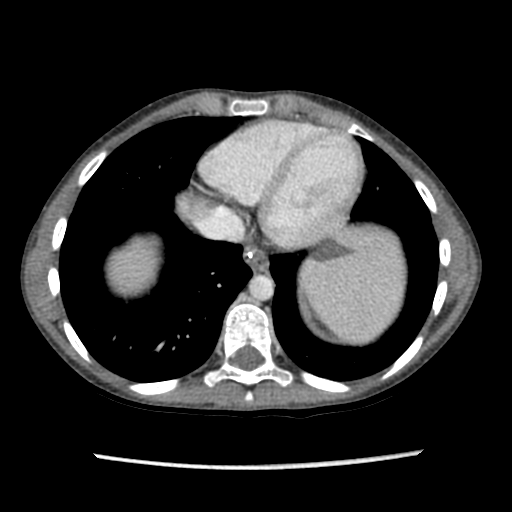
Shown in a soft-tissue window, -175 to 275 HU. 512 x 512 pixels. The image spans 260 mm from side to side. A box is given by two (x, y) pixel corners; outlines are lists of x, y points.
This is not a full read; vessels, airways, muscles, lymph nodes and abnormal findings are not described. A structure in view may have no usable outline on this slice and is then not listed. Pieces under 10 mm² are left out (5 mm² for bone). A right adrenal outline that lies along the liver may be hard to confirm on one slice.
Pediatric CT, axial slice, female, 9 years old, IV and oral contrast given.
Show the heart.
Outline (258, 118) (280, 118) (337, 128) (354, 137) (359, 146) (365, 164) (365, 177) (359, 193) (341, 224) (311, 245) (290, 251) (276, 247) (261, 232) (252, 207) (210, 188) (196, 172) (199, 159) (209, 147).
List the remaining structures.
- Right lung: outline (188, 116) (238, 116) (241, 119) (203, 151) (188, 183) (173, 196) (172, 211) (193, 234) (207, 240) (240, 245) (241, 257) (251, 270) (251, 276) (225, 311) (217, 341) (202, 364) (179, 377) (134, 381) (96, 360) (72, 326) (60, 291) (60, 249) (80, 192) (106, 158) (136, 134) (162, 122) with a hole (143, 229) (153, 229) (163, 237) (165, 264) (159, 282) (148, 296) (125, 303) (107, 291) (101, 266) (112, 246) (132, 232)
- Liver: outline (154, 235) (160, 239) (160, 258) (153, 280) (144, 290) (138, 293) (128, 296) (118, 294) (111, 287) (107, 276) (110, 255) (114, 250) (136, 236); outline (185, 190) (192, 190) (205, 194) (213, 198) (216, 201) (216, 205) (209, 212) (201, 217) (193, 220) (183, 219) (176, 213) (175, 203) (177, 196); outline (356, 224) (374, 224) (388, 228) (399, 237) (400, 247) (382, 246) (350, 248) (336, 241) (335, 235) (339, 230) (345, 226)
- Vertebral canal: outline (246, 345) (254, 347) (261, 355) (261, 361) (259, 365) (252, 369) (244, 369) (234, 363) (234, 353) (238, 349)
- Esophagus: outline (248, 244) (257, 245) (264, 251) (268, 261) (268, 266) (265, 270) (256, 272) (245, 260) (244, 251) (245, 246)
- Left lung: outline (359, 138) (383, 150) (415, 186) (431, 216) (438, 241) (439, 264) (429, 313) (408, 347) (376, 373) (337, 381) (302, 369) (283, 350) (272, 320) (275, 283) (269, 260) (276, 253) (292, 253) (301, 258) (296, 273) (299, 313) (308, 329) (326, 342) (364, 346) (376, 341) (395, 321) (404, 304) (407, 261) (400, 238) (393, 230) (372, 221) (352, 219) (352, 210) (366, 173)
- Spleen: outline (378, 249) (397, 249) (402, 253) (404, 280) (398, 309) (390, 323) (371, 339) (342, 341) (319, 318) (306, 297) (299, 279) (302, 266) (308, 260) (328, 260) (359, 250)
- Bone: (48, 268)-(59, 295); (52, 218)-(66, 248); (64, 323)-(88, 360); (79, 152)-(105, 184); outline (169, 380) (176, 380) (175, 386) (169, 391) (160, 394) (142, 394) (131, 388) (131, 386) (137, 384) (147, 384); outline (240, 304) (254, 305) (266, 315) (271, 340) (269, 345) (271, 361) (275, 366) (291, 375) (291, 380) (284, 386) (277, 384) (271, 378) (264, 378) (254, 383) (244, 383) (227, 377) (214, 381) (211, 386) (205, 382) (204, 379) (209, 373) (220, 371) (226, 362) (241, 370) (251, 371) (266, 361) (266, 358) (256, 347) (247, 347) (244, 344) (226, 357) (224, 345) (226, 320) (230, 311); outline (235, 100) (239, 100) (242, 102) (263, 100) (267, 104) (267, 108) (263, 113) (259, 114) (235, 114) (230, 109) (232, 103); outline (305, 373) (333, 382) (337, 382) (346, 386) (347, 389) (342, 392) (330, 392) (319, 389) (306, 382) (303, 376); (348, 124)-(377, 141); outline (419, 337) (422, 339) (422, 341) (416, 353) (403, 366) (385, 378) (384, 375) (393, 367) (396, 361); (416, 181)-(436, 211); (433, 282)-(447, 313); (440, 239)-(450, 265)
- Body surface (skin): outline (200, 88) (298, 90) (343, 102) (374, 120) (409, 147) (449, 192) (465, 216) (478, 245) (481, 260) (479, 284) (467, 313) (453, 334) (407, 378) (371, 397) (314, 409) (211, 411) (162, 407) (125, 399) (92, 384) (77, 373) (40, 332) (22, 294) (21, 263) (28, 236) (47, 199) (74, 162) (115, 126) (156, 100)